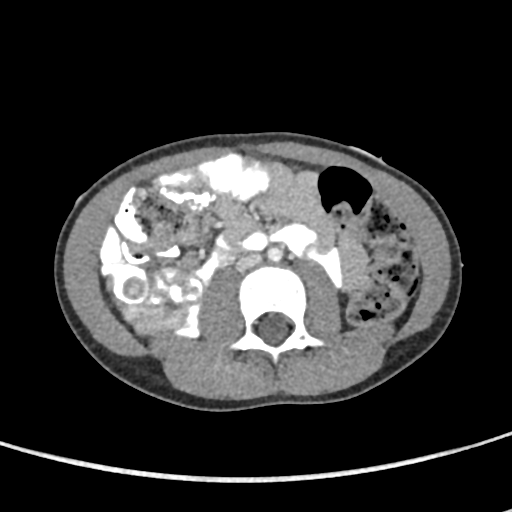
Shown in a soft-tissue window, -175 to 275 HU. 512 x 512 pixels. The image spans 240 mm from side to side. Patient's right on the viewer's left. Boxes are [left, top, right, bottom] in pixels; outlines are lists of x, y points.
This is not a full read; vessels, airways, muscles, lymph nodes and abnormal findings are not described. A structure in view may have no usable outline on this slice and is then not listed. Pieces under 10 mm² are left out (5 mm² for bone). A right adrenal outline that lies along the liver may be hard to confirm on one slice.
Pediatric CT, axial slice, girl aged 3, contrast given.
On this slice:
[{"structure": "small bowel", "location": ["outline 233,152 259,162 281,162 294,173 303,170 315,172 314,184 323,213 342,232 358,239 363,248 367,261 365,284 355,293 345,293 335,286 319,263 297,257 284,241 273,241 262,250 240,255 233,265 221,266 213,273 198,309 201,333 198,338 175,334 139,335 106,292 105,280 100,273 99,249 108,225 111,223 115,229 121,258 131,266 169,265 189,251 197,252 197,257 204,259 205,247 213,242 211,230 222,227 222,220 209,210 192,210 186,203 173,201 157,189 150,178"], "area": "area 48.7 cm²"},
{"structure": "large bowel", "location": ["outline 132,186 155,188 168,200 185,205 190,211 212,214 216,221 209,226 211,242 200,247 181,246 181,255 164,264 137,265 127,262 122,254 113,216", "[246, 149, 271, 160]", "[288, 163, 302, 172]", "outline 329,164 344,164 365,175 401,213 415,239 419,287 402,315 386,323 357,327 346,320 350,298 367,283 369,263 361,240 342,230 324,212 316,176 322,167"], "area": "area 33.4 cm²"},
{"structure": "bone", "location": ["outline 262,268 287,270 299,280 305,298 303,324 308,334 318,340 319,344 288,349 275,356 262,349 241,349 234,345 247,330 240,306 241,284 249,274 with a hole 266,311 282,312 295,324 293,333 277,348 265,344 249,329 250,324"]},
{"structure": "body surface (skin)", "location": ["outline 247,132 300,133 364,150 425,188 437,201 453,229 461,258 461,285 447,327 414,362 359,395 331,403 272,405 228,412 201,411 168,403 128,385 100,365 78,340 61,309 54,278 56,246 71,209 92,184 126,160 157,146 196,136"]}]